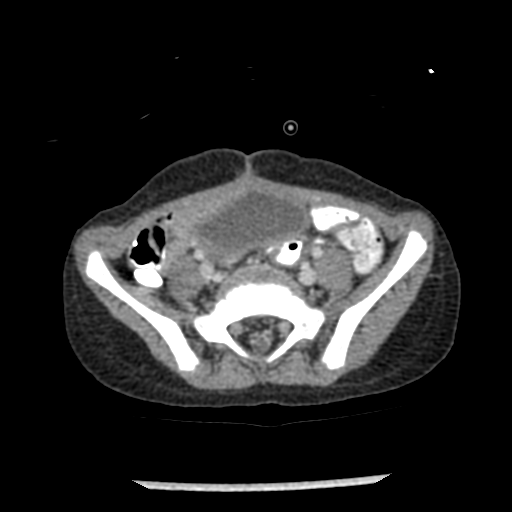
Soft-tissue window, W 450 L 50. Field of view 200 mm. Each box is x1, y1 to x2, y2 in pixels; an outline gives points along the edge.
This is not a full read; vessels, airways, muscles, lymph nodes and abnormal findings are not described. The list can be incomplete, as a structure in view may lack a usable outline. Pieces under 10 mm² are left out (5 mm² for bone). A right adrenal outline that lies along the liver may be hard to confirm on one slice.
Axial CT image, boy, younger than 2 years, with intravenous and oral contrast.
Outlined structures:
Small intestine: outline [216, 198, 217, 201, 195, 217, 187, 227, 199, 244, 188, 248, 175, 258, 165, 275, 153, 267, 134, 267, 129, 263, 126, 250, 134, 235, 147, 221, 166, 210, 186, 207, 203, 200]
Large intestine: x1=128 y1=264 x2=163 y2=287; x1=263 y1=234 x2=306 y2=268; outline [314, 205, 344, 206, 358, 210, 368, 216, 377, 225, 383, 236, 384, 252, 379, 265, 372, 271, 365, 273, 355, 271, 352, 259, 345, 246, 335, 236, 318, 229, 313, 224, 310, 217, 310, 208]
Urinary bladder: outline [253, 185, 281, 192, 299, 201, 308, 213, 305, 228, 279, 241, 229, 257, 214, 252, 190, 232, 189, 226, 202, 213, 231, 194]
Skeleton: outline [93, 251, 99, 252, 102, 261, 112, 277, 126, 292, 149, 309, 173, 320, 177, 324, 189, 348, 198, 360, 198, 363, 192, 370, 181, 370, 170, 347, 161, 334, 125, 301, 88, 276, 86, 266, 88, 257]; outline [249, 282, 285, 286, 309, 308, 319, 310, 324, 319, 314, 336, 311, 339, 298, 340, 271, 361, 267, 359, 294, 329, 289, 320, 277, 315, 249, 315, 226, 326, 231, 338, 247, 356, 240, 355, 225, 343, 204, 338, 194, 325, 194, 320, 212, 312, 215, 305, 231, 289]; outline [412, 230, 419, 233, 425, 241, 426, 248, 424, 252, 365, 313, 353, 331, 343, 365, 330, 369, 322, 361, 322, 357, 335, 332, 340, 316, 348, 308, 367, 297, 385, 279, 398, 260, 408, 234]
Outer skin contour: outline [215, 148, 245, 153, 279, 149, 327, 160, 425, 207, 445, 233, 460, 279, 459, 315, 448, 353, 429, 372, 401, 387, 316, 405, 264, 403, 184, 407, 131, 397, 99, 382, 81, 364, 66, 334, 63, 271, 72, 239, 94, 215, 126, 201, 169, 164]